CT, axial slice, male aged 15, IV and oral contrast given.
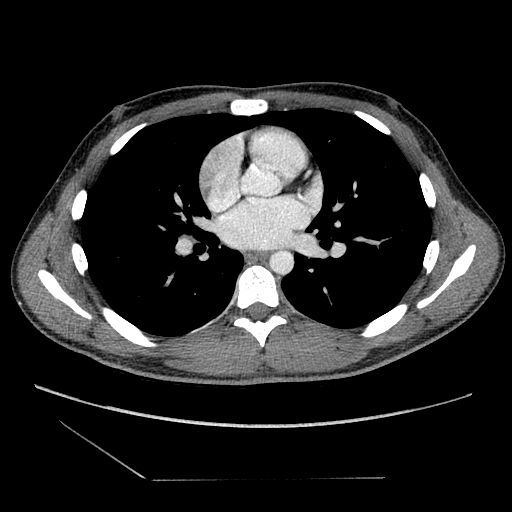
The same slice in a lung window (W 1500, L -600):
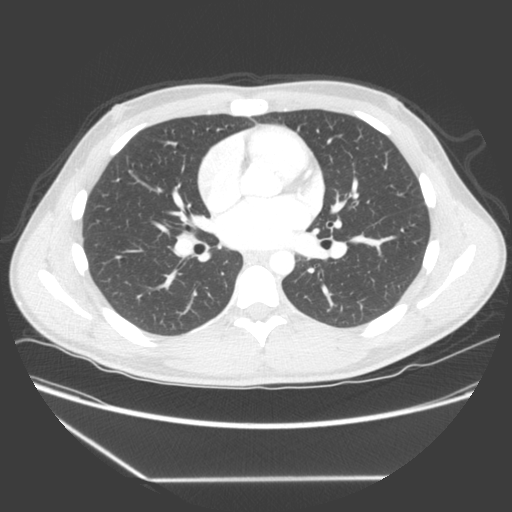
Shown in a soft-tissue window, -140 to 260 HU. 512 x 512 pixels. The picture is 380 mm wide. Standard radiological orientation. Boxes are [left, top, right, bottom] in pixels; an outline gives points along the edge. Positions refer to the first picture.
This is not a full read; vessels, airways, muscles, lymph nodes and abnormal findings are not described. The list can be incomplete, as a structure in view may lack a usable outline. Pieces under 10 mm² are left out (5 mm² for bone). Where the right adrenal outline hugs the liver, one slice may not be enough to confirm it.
Outlined structures:
Right lung at outline 201,114 248,118 263,115 261,123 225,137 203,156 197,172 197,188 207,216 186,215 177,191 179,184 172,193 178,210 171,213 184,224 212,234 218,240 218,248 236,250 243,264 227,304 214,317 179,335 150,333 117,312 93,281 82,245 82,217 88,195 106,165 133,136 166,120 with a hole 157,223 161,223 168,230 163,232 156,225 with a hole 184,231 190,231 210,247 210,257 205,262 196,256 182,258 173,252 177,236 with a hole 174,270 176,275 172,283 161,288 165,276. Heart at outline 261,126 284,128 303,142 321,175 322,200 317,213 292,246 237,249 223,243 216,235 210,210 200,190 199,173 213,147 238,133. Esophagus: [247, 250, 267, 261]. Spinal canal: [248, 302, 268, 319]. The left lung is at outline 311,108 349,114 384,134 417,177 429,212 429,239 419,272 390,309 354,327 335,327 310,317 290,302 282,288 282,280 294,268 296,255 308,260 340,258 348,247 344,241 333,239 329,248 324,248 317,237 319,230 309,227 322,209 324,199 322,171 310,148 295,131 264,121 268,112 with a hole 355,179 358,196 353,198 350,195 351,183 with a hole 336,196 345,203 340,210 332,212 with a hole 337,219 342,225 334,228 333,223 with a hole 356,235 373,239 392,238 383,242 378,250 362,242 352,242 with a hole 323,285 331,294 331,306 321,290. Bones: outline 40,270 44,270 52,275 60,287 84,311 88,313 90,317 87,318 82,316 74,311 67,304 52,295 39,278 38,272; [71, 191, 86, 219]; [71, 244, 87, 273]; outline 106,308 133,325 153,345 145,346 136,344 120,334 111,326 106,319 103,313 104,309; outline 141,124 144,125 137,130 116,152 111,152 111,147 117,139 126,132; [231, 99, 267, 115]; outline 273,316 282,317 285,320 285,322 282,324 278,324 269,332 262,346 259,344 257,339 245,328 234,324 234,322 239,318 246,318 253,323 257,321 265,323; [237, 265, 278, 308]; outline 357,111 367,114 380,121 387,127 389,133 385,133 379,130 361,118 355,113; outline 402,304 405,306 406,309 403,315 392,326 374,336 363,335 369,325 374,320; outline 471,245 475,246 475,251 472,260 465,272 451,281 428,304 423,307 418,307 417,304 420,301 429,297 440,287 449,275 455,261; [420, 174, 435, 206]; [423, 241, 439, 272]. The skin surface is at outline 297,82 339,82 380,92 396,100 434,136 455,173 491,218 503,241 505,255 501,275 489,296 469,318 431,343 358,375 320,381 225,387 169,383 119,371 59,345 29,321 12,291 10,273 14,253 33,214 72,153 104,116 125,102 180,86 206,84 255,88.